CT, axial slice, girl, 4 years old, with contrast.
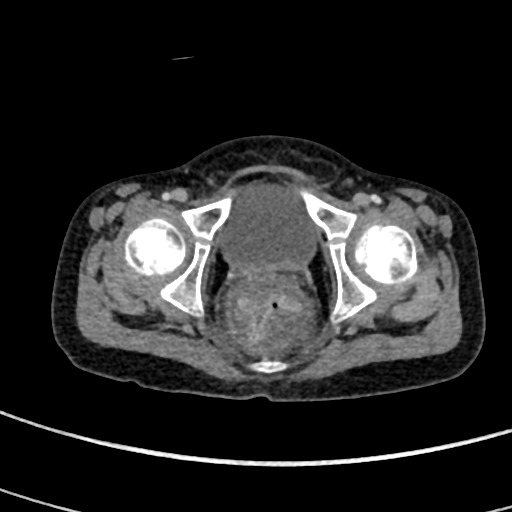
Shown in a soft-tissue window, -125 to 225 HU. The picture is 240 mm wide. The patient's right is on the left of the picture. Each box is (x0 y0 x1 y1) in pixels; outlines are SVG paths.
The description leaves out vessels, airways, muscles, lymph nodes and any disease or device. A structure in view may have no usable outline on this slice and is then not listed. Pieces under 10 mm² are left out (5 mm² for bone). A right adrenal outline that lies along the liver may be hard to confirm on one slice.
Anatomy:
| Structure | Location |
|---|---|
| Urinary bladder | outline M246 186L282 187L300 199L315 233V246L307 258L268 264H239L225 257L221 247L224 230L238 194Z |
| Rectum | outline M258 273L279 274L297 282L307 292L311 303L305 332L292 349L278 356L257 358L251 355L237 340L226 319L225 302L230 289L246 277Z |
| Right femoral head | outline M154 218L165 220L171 224L181 234L184 241L185 252L181 262L173 271L165 275L140 273L129 265L125 256L124 246L128 234L140 223Z |
| Left femoral head | outline M374 225L396 226L409 234L414 245L417 264L415 271L407 280L397 284L377 281L357 263L354 256L356 243L364 232Z |
| Other bones | outline M197 242L203 246H209L200 278L199 292L202 310V315L200 317L187 313L165 299L161 294V291L168 284L181 276L190 266L194 258Z; outline M227 198L230 200L228 214L223 222L213 232L211 239L202 236H197L187 224L182 213Z; (251 361 285 371); outline M305 193L312 195L339 210L355 216L353 225L345 237L334 236L331 239L328 238V234L326 231L318 225L311 217L303 195Z; outline M341 243L345 244L343 255L350 272L364 285L373 290L376 296L372 301L355 313L342 319L337 325H333L330 321V316L334 313L338 300V280L330 245Z |
| Outer skin contour | outline M260 135L291 136L317 142L370 170L434 188L459 206L475 238L485 308L481 347L462 373L435 385L364 399L282 403L155 391L94 375L76 366L65 355L52 328V288L64 235L84 199L112 181L170 168L220 143Z |